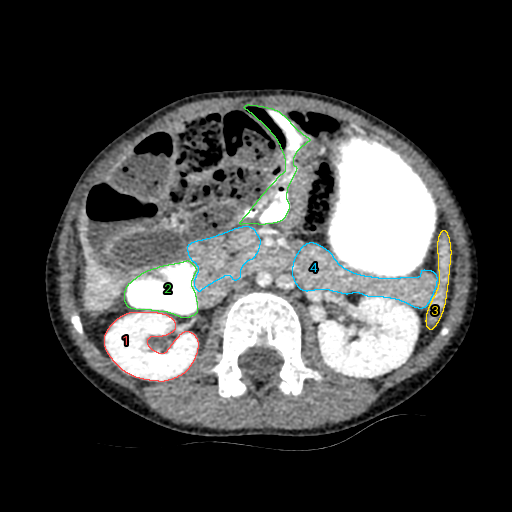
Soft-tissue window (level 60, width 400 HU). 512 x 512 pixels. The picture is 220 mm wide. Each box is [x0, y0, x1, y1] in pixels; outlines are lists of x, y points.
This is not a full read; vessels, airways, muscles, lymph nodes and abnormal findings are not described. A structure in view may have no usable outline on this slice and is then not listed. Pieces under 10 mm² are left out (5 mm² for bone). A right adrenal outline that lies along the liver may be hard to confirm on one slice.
Axial CT, male, 7 years old, IV contrast given.
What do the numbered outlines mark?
1: right kidney
2: small intestine
3: spleen
4: pancreas
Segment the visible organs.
Liver at outline 83,211 87,219 89,243 96,260 104,269 117,274 123,282 123,290 114,305 108,310 98,313 90,313 84,307 86,267 80,235 81,216. Large intestine at outline 223,108 238,108 260,123 278,145 283,168 234,224 212,235 189,241 185,246 186,258 148,267 128,280 106,268 91,242 85,210 89,189 108,175 148,134; outline 294,108 316,110 343,122 343,129 331,151 334,185 324,230 314,236 291,233 279,225 286,219 291,208 289,191 298,172 294,161 299,152 314,139 286,114 287,110. Right kidney at outline 129,312 157,312 174,320 175,329 172,332 162,336 151,336 147,340 148,345 159,353 165,352 182,332 189,331 195,335 198,341 197,353 184,373 164,381 143,379 125,372 112,360 104,346 104,335 117,318. The small intestine is at outline 186,260 190,261 196,268 191,281 198,308 194,315 180,317 166,311 135,309 126,305 124,291 133,279 147,270; outline 247,104 279,111 310,139 296,152 293,158 293,164 297,168 286,193 289,209 282,220 273,223 239,223 266,189 285,170 285,159 280,145 270,131 243,107. Pancreas at outline 242,226 253,228 260,239 255,256 242,266 238,279 234,280 229,275 225,275 198,291 194,286 198,267 188,255 188,244; outline 309,242 328,250 344,268 365,276 417,277 421,270 431,270 437,277 435,289 427,305 422,308 398,299 367,296 358,292 346,294 328,289 302,290 294,281 292,266 300,248. Duodenum at [198, 278, 230, 306]; [241, 256, 292, 274]. Spinal canal: [243, 348, 277, 379]. Left kidney at outline 368,298 383,298 409,306 418,316 419,332 412,352 404,363 377,377 356,378 328,365 320,350 317,331 323,321 332,320 357,338 368,325 358,318 360,304. The stomach is at outline 354,135 374,139 398,153 433,198 437,214 433,240 420,264 405,275 379,276 354,271 336,258 328,243 327,227 337,186 335,149 341,139. Spleen at outline 442,230 445,230 447,232 451,250 448,284 445,304 441,316 436,325 432,329 429,329 426,326 425,320 428,307 439,283 437,241 438,236. Bones at [73, 317, 80, 329]; outline 253,293 278,296 296,314 301,359 307,368 318,375 317,378 307,377 297,394 286,393 281,389 280,372 284,359 275,347 265,342 247,347 238,356 240,380 245,388 243,392 225,397 219,391 218,376 214,369 223,352 226,317 237,300. Skin surface: outline 274,89 312,93 355,106 399,131 430,158 457,196 473,235 478,265 473,314 458,348 430,381 398,406 355,427 308,437 208,437 181,433 156,424 112,400 93,385 69,358 54,330 48,308 48,252 58,222 85,171 97,155 118,137 163,107 189,96.